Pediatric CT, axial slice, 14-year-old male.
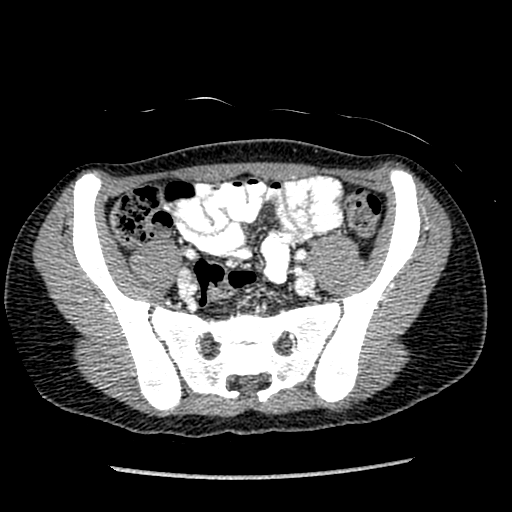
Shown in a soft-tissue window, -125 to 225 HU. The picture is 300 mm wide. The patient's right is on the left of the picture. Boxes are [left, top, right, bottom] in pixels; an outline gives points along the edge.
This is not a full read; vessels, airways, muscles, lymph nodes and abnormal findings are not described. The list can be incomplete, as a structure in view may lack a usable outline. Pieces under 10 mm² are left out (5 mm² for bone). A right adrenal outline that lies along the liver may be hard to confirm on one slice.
Anatomy:
Small intestine: outline 316,175 329,175 340,182 343,194 339,204 343,221 335,230 307,237 289,249 289,265 282,283 275,284 267,278 263,271 265,259 260,251 262,241 273,228 284,228 276,216 277,202 274,199 262,204 252,225 239,224 252,251 246,259 202,251 174,227 167,238 153,236 149,220 163,206 159,189 162,182 184,179 216,186 229,179 245,180 251,176 269,183; about 41.5 cm² on this slice. Large intestine: [109, 186, 160, 246]; outline 199,256 203,256 212,262 221,264 229,269 253,270 257,274 257,280 252,285 231,295 220,297 207,306 201,307 198,304 198,284 192,267 192,264; [342, 190, 382, 236]; about 19.1 cm² on this slice. Skeleton at outline 394,171 410,175 415,186 419,234 411,256 385,287 372,312 360,347 358,372 346,395 336,401 327,401 314,386 319,360 336,332 334,328 324,339 323,347 306,376 291,387 271,394 265,401 260,401 257,393 272,383 271,374 266,371 228,375 225,387 229,392 238,392 235,397 195,391 181,374 166,341 159,338 178,377 180,395 177,403 167,409 159,409 148,401 140,388 135,362 116,313 107,308 105,305 109,300 83,270 74,251 73,201 78,180 92,174 100,181 94,202 94,219 104,262 116,287 133,300 149,303 149,315 159,306 172,312 194,315 209,325 232,317 269,318 278,316 282,311 333,303 340,307 341,318 344,315 343,299 366,289 385,261 395,220 395,192 391,180 with a hole 207,329 222,344 219,355 213,360 206,360 197,353 199,346 195,339 with a hole 284,330 298,339 297,347 287,357 278,355 271,344 with a hole 278,371 287,375 284,381 278,379. Outer skin contour at outline 256,138 299,140 352,154 397,154 418,163 442,184 469,224 485,279 487,326 483,347 474,365 447,388 399,413 370,423 309,432 207,437 143,435 69,413 47,400 22,359 1,294 12,246 30,213 66,174 85,164 133,162 190,146.